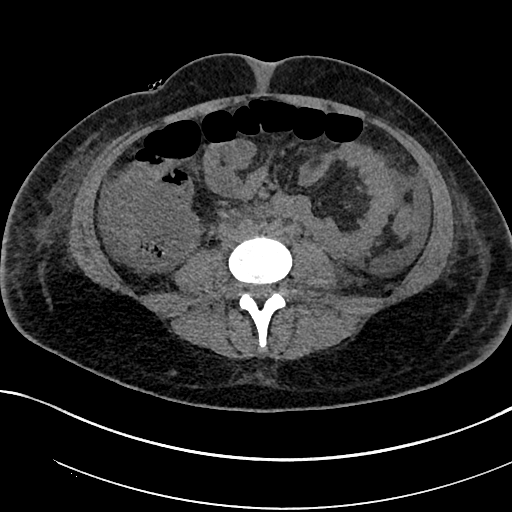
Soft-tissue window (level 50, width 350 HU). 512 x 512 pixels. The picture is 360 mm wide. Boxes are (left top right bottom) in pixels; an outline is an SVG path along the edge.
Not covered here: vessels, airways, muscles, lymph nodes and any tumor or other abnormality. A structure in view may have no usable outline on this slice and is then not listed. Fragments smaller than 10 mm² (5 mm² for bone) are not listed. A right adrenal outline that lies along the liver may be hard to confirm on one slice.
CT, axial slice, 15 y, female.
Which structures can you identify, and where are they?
[{"structure": "large intestine", "location": ["outline M179 119H192L201 129V145L193 157L190 175L193 183L191 204L201 220L203 238L173 271L144 275L124 262L121 235L108 210V189L111 179L127 167L132 153L141 146L145 135Z", "(392 206 419 241)"], "area": "57.7 cm²"},
{"structure": "small intestine", "location": ["outline M255 98L349 114L364 121L359 140L375 147L385 157L396 188L395 210L365 257L350 262L333 260L307 233L302 221L279 217L258 219L252 214L254 207L269 201L275 192L306 194L310 199L311 212L317 218L331 217L344 233L358 228L368 209L369 195L354 167L336 159L317 184L304 187L297 181L303 165L312 164L323 152L340 147L334 141L317 138L307 142L289 132H260L250 139L257 146L254 160L237 172L240 178H244L266 158L269 160L267 178L252 200L216 195L203 186L197 170L204 145L202 115Z", "(279 149 285 157)"], "area": "78.1 cm²"},
{"structure": "bones", "location": ["(229 238 291 283)", "outline M275 293L279 294L283 298L285 304L282 307H279L274 310L271 314L267 325L265 345L261 346L256 324L250 313L246 309L241 307L239 302L241 297L244 294H247L254 301L257 308L260 311L263 309L266 301Z"]},
{"structure": "skin surface", "location": ["outline M213 54H242L263 61L323 56L348 62L400 90L443 129L467 157L510 225L511 327L486 359L436 387L381 401L282 413L224 411L167 401L113 383L33 343L14 326L1 305V230L30 171L57 140L95 110L127 94L159 90L173 80L184 65Z"]}]